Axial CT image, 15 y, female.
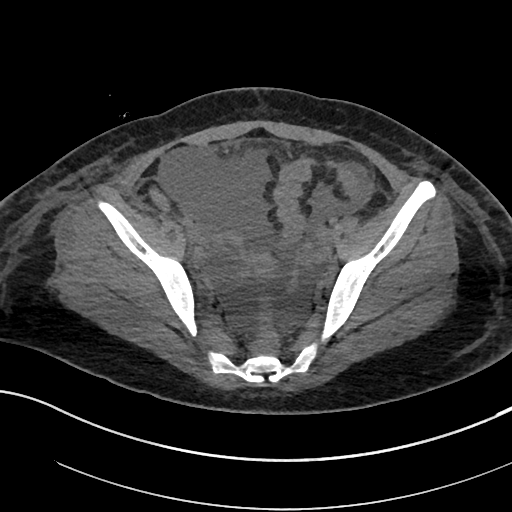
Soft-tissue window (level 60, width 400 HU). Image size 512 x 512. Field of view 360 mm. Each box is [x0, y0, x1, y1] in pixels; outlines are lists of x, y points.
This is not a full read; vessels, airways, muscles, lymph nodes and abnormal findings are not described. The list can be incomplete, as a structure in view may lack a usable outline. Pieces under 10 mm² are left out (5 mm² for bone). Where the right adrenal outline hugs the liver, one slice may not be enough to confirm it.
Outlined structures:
Gonad: [149, 183, 170, 212]
Small bowel: outline 179,216 199,221 202,223 206,230 209,241 209,250 206,260 199,271 196,271 190,265 189,246 177,218
Large bowel: outline 225,232 235,233 244,240 244,261 240,257 237,247 234,244 228,243 224,240 222,235; [272, 157, 316, 242]; outline 325,161 335,161 347,170 351,171 356,176 357,189 354,195 348,196 344,193 342,186 336,177 335,168 332,166 326,166 324,164
Uterus with cervix: [246, 248, 276, 279]
Rectum: outline 263,293 268,294 272,300 272,322 280,339 280,348 276,355 270,353 254,355 247,348 247,344 256,342 260,336 259,299 260,295
Bone: outline 101,202 108,203 115,208 157,254 174,259 183,268 192,291 195,335 191,333 172,307 152,269 122,241 99,207; outline 311,344 316,345 316,350 307,368 304,371 288,373 276,381 272,381 269,378 276,373 274,370 259,373 254,371 250,372 253,376 261,376 263,379 261,381 248,381 241,376 229,372 216,373 213,370 213,364 208,356 210,352 222,354 237,367 242,366 251,358 268,356 277,359 284,367 289,368 296,362 303,349; outline 424,181 433,186 434,195 420,205 395,245 371,270 345,321 324,339 322,334 328,304 342,268 348,262 367,255 376,246 402,206 419,184
Body surface (skin): outline 247,86 296,90 352,102 380,112 452,156 510,211 510,355 454,383 364,409 316,415 253,415 188,407 123,389 35,349 0,341 1,197 71,150 123,122 159,114 210,92